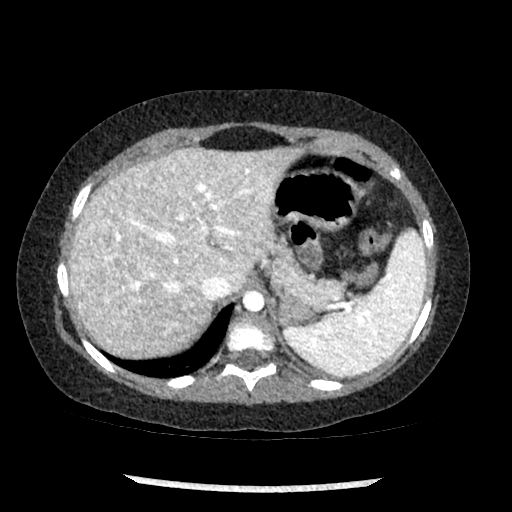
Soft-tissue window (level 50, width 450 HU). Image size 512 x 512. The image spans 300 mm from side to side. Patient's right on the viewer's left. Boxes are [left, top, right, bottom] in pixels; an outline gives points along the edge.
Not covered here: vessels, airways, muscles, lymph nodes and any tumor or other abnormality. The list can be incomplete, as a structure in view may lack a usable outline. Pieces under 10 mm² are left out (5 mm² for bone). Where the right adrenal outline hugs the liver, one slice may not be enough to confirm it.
Axial CT image, female aged 8, IV contrast given.
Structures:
Liver: outline 290,146 301,147 305,151 286,168 272,190 269,249 243,285 217,302 193,342 179,352 143,359 119,357 98,346 78,317 70,295 67,271 74,229 94,191 125,168 173,150 254,151
Right lung: outline 228,306 230,307 231,312 229,314 225,332 211,356 197,368 189,370 190,366 185,365 185,371 182,373 161,375 158,372 152,375 147,375 145,373 133,371 122,365 122,363 124,364 127,362 141,362 145,364 151,362 164,362 169,367 171,360 187,354 202,339 218,315
Pancreas: outline 274,235 283,241 308,277 313,280 335,279 343,282 345,284 343,297 337,302 328,303 321,312 318,312 306,301 277,295 268,285 264,275 264,266 270,255
Stomach: outline 307,169 335,171 356,187 357,209 342,227 325,231 303,218 281,220 273,215 273,193 281,177 292,171; [277, 298, 315, 325]
Spleen: outline 409,226 417,232 423,245 426,277 417,317 398,349 376,367 347,377 327,373 296,353 289,345 283,328 308,326 328,314 350,312 356,300 370,292 386,273 395,242
Small intestine: [288, 220, 324, 270]
Large intestine: outline 331,154 344,154 358,162 373,168 375,170 375,177 372,183 367,187 362,187 335,169 328,167 311,166 313,158 317,156; outline 367,227 371,227 378,231 389,230 392,233 392,237 387,251 378,259 381,267 379,274 370,287 361,290 346,283 338,272 344,267 361,267 365,264 366,258 358,252 357,247 358,233
Bones: [57, 264, 68, 295]; [72, 185, 90, 217]; outline 84,340 93,346 111,364 114,370 113,371 109,371 102,367 88,353 84,346; [168, 376, 194, 388]; outline 227,364 231,364 247,372 253,372 261,367 264,368 270,364 273,364 275,366 275,372 259,378 252,389 249,390 241,377 233,374 221,375; [228, 324, 272, 350]; [310, 379, 341, 390]; [390, 168, 400, 178]; outline 428,300 430,302 430,310 425,323 417,336 411,342 410,338 415,323; [422, 220, 432, 247]
Skin surface: outline 261,88 309,90 349,98 395,121 418,145 455,207 469,252 467,300 446,350 424,380 392,406 299,433 184,431 135,421 73,400 56,386 38,361 22,321 16,290 18,255 24,232 54,170 83,135 113,114 139,102 191,90